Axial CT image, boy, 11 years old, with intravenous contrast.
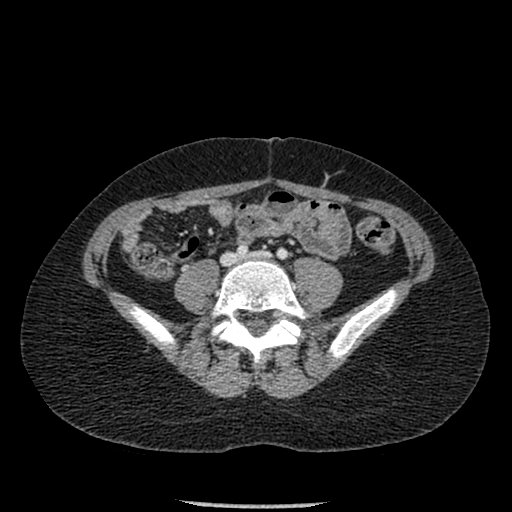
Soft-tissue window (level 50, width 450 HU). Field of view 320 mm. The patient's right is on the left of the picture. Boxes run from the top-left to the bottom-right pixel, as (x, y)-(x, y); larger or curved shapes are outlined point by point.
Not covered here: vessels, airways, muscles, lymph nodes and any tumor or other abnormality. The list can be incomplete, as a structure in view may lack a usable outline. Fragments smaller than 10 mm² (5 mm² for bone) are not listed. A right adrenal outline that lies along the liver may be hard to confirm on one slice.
Outlined structures:
[{"structure": "small bowel", "location": ["outline (274, 190) (325, 198) (343, 206) (351, 225) (351, 242) (345, 255) (333, 261) (308, 253) (289, 235) (259, 237) (250, 245) (240, 245) (236, 242) (234, 227) (222, 226) (204, 204) (191, 205) (178, 213) (154, 209) (143, 219) (137, 240) (127, 250) (122, 248) (122, 227) (151, 206) (204, 200) (229, 204) (256, 203)", "outline (193, 234) (199, 238) (200, 244) (198, 250) (194, 255) (184, 261) (175, 261) (172, 255) (182, 245) (184, 240)"]},
{"structure": "large bowel", "location": ["outline (141, 243) (153, 244) (165, 253) (173, 265) (174, 270) (170, 278) (166, 280) (156, 280) (139, 273) (130, 265) (128, 253) (134, 246)", "outline (370, 215) (377, 216) (389, 222) (395, 230) (395, 244) (387, 253) (378, 252) (366, 246) (358, 237) (358, 224) (365, 217)"]},
{"structure": "bone", "location": ["outline (136, 308) (144, 311) (160, 323) (169, 333) (172, 338) (172, 341) (160, 341) (150, 331) (146, 329) (131, 313) (134, 312)", "outline (232, 318) (244, 327) (254, 338) (261, 338) (273, 326) (283, 319) (295, 324) (300, 331) (299, 335) (296, 336) (297, 340) (295, 343) (263, 348) (259, 352) (259, 359) (256, 361) (254, 359) (254, 355) (246, 347) (235, 345) (221, 337) (220, 331) (216, 334) (213, 333) (213, 329) (216, 326) (224, 321) (230, 322)", "outline (249, 261) (267, 262) (281, 269) (287, 277) (296, 301) (305, 312) (303, 317) (278, 308) (262, 310) (236, 308) (231, 314) (214, 313) (214, 306) (220, 297) (219, 293) (224, 279) (235, 267)", "outline (390, 290) (392, 290) (394, 293) (394, 299) (389, 309) (372, 321) (355, 339) (345, 353) (340, 356) (336, 356) (330, 347) (348, 320)"]},
{"structure": "body surface (skin)", "location": ["outline (216, 137) (306, 138) (342, 148) (397, 176) (455, 232) (477, 270) (489, 311) (490, 330) (481, 374) (463, 404) (444, 423) (409, 441) (358, 451) (308, 453) (256, 445) (220, 453) (192, 454) (137, 449) (92, 437) (67, 423) (49, 406) (24, 363) (20, 347) (26, 296) (42, 261) (75, 217) (121, 174) (176, 146)"]}]